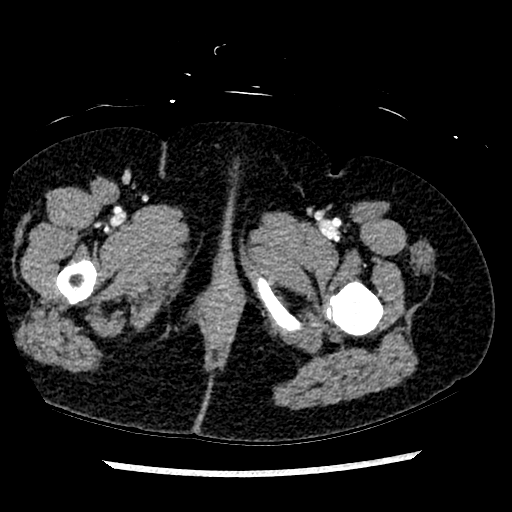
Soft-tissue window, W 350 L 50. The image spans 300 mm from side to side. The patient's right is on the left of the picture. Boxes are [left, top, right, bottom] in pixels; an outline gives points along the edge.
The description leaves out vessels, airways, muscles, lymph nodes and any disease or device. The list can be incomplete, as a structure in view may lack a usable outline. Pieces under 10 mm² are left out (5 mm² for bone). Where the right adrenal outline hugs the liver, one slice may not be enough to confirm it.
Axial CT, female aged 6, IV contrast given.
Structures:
The right proximal femur is at [57, 260, 96, 303]. Left proximal femur: [327, 281, 382, 335]. Other bones at outline 260,278 262,278 268,284 269,288 277,300 287,312 294,317 299,323 298,328 288,330 277,323 260,295 257,283. The skin surface is at outline 211,121 252,122 283,128 308,138 336,163 360,156 381,158 409,170 438,190 475,237 491,279 495,308 493,330 487,351 478,366 444,392 408,411 358,429 299,441 224,441 151,433 82,417 51,404 26,367 1,298 1,213 17,170 44,148 84,132 127,126 167,134 184,126.